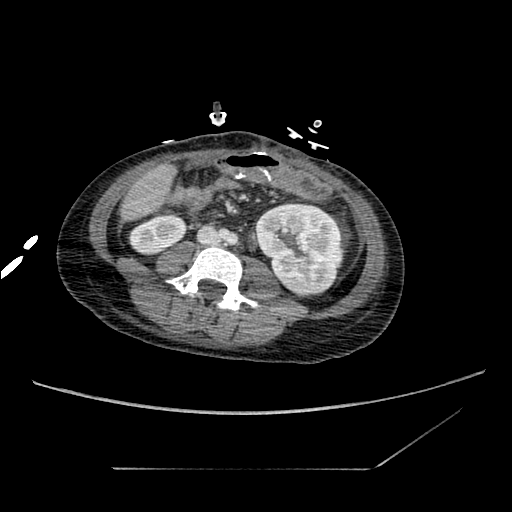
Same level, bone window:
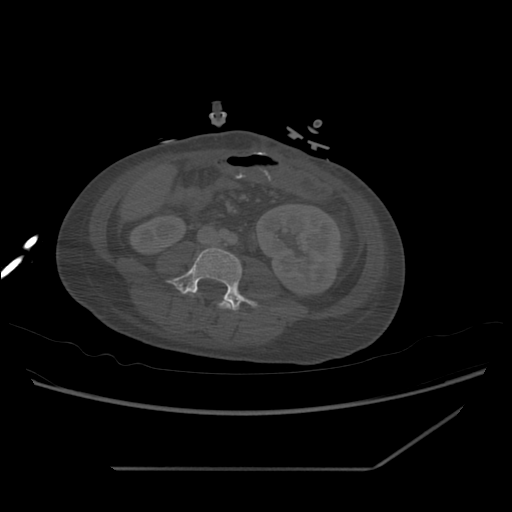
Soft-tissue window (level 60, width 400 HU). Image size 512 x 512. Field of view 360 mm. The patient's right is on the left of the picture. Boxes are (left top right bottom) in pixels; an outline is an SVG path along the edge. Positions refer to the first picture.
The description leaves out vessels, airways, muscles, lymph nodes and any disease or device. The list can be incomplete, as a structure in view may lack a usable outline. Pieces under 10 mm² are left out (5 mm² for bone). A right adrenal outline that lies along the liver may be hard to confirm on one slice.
Axial CT, 15 y, girl, contrast-enhanced.
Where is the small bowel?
Outline M246 151H264L294 168H303L331 185L333 198L328 204H318L288 189L248 180L240 183L241 189L217 190L206 207L181 209L166 204L167 196L178 185L204 188L219 178L220 173L212 164L202 168L185 169L183 163L187 159Z.
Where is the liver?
Outline M162 164H171L174 166L175 173L159 207L137 219L131 221L124 220L120 213V207L128 191L141 177Z.
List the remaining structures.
Right kidney: (130 215 185 254)
Left kidney: outline M284 204L314 206L330 216L337 225L343 244L341 263L331 285L319 293L303 295L286 287L275 274L271 257L259 245L256 234L259 218L272 208Z
Bone: outline M213 246L229 252L239 260L241 274L237 289L241 295L255 302L257 305L252 306L242 301L236 310L220 307L218 304L223 299L227 286L223 282L211 277L201 278L197 282V291L193 294L189 292L184 294L167 281L186 273L193 265L198 254Z
Body surface (skin): outline M228 129L287 142L293 149L310 157L319 156L346 169L386 209L403 251V286L390 322L368 345L347 355L309 365L225 359L177 351L152 345L110 327L76 300L64 285L56 257L60 230L76 199L100 173L132 154L163 142Z